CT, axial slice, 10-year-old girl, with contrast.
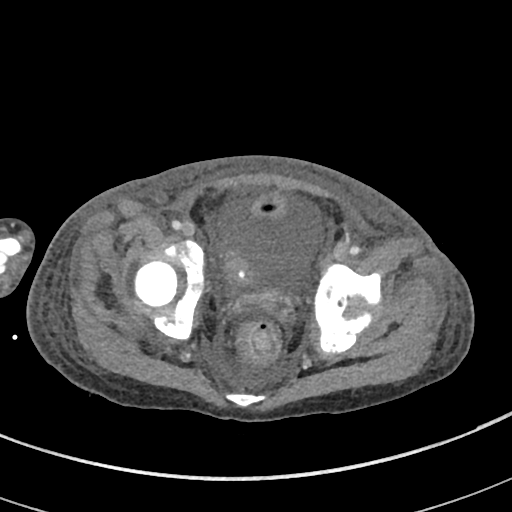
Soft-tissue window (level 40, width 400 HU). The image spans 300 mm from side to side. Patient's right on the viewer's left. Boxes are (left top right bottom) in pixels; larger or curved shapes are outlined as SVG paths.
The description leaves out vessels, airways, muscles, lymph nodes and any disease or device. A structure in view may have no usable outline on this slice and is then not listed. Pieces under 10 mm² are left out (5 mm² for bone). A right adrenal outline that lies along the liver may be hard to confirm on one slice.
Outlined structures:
The urinary bladder is at (224 249 255 288); (251 194 287 219). The rectum is at (236 315 282 368). Uterus and cervix: (254 292 279 313). Right femoral head: (135 260 177 307). The left femoral head is at (355 300 363 308). Other bones: outline M7 238L14 239L18 243L19 248L15 253L8 255L6 257L3 263V269L1 271L0 245L1 240Z; outline M186 240L195 243L203 253L201 268L202 282L201 292L193 310L191 329L189 334L181 339L172 337L161 331L156 326L155 320L159 317H163L166 323L172 324L175 321L174 314L176 307L186 293L188 287L186 268L179 258L169 255L166 252L169 247Z; (230 394 260 405); outline M335 264L346 266L363 276L377 274L379 276V299L371 303L361 294L348 295L342 312L343 318L352 320L367 314L369 321L356 334L355 341L348 348L342 351H326L320 343L321 329L316 318V294L320 281L328 269Z. Skin surface: outline M241 155L296 158L337 170L388 197L423 228L463 276L473 303L471 342L465 356L450 374L394 401L350 413L240 422L183 409L120 405L83 391L42 357L28 332L25 291L18 288L2 296L0 293L1 218L23 222L43 246L79 207L114 186L182 164Z.